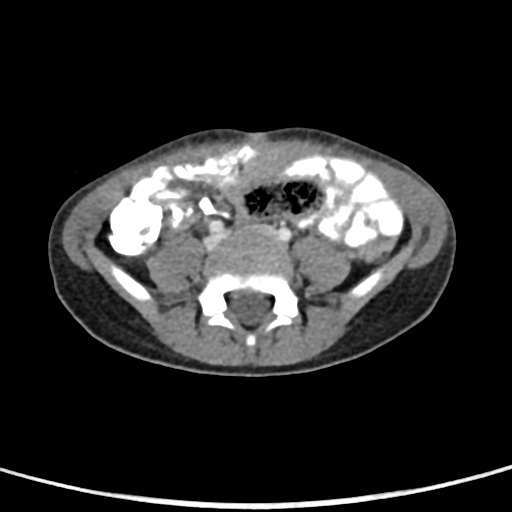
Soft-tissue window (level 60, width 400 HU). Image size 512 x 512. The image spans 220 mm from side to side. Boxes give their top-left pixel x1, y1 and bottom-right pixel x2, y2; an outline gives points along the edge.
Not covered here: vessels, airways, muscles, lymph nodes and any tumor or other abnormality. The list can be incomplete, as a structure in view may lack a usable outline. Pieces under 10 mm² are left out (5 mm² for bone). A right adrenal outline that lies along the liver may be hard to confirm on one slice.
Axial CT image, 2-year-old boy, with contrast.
On this slice:
Large bowel: outline [124, 197, 139, 204, 157, 205, 162, 210, 162, 223, 157, 239, 153, 250, 148, 253, 124, 255, 117, 252, 110, 243, 110, 216, 117, 203]; outline [288, 179, 314, 181, 323, 194, 321, 207, 316, 211, 302, 215, 273, 220, 254, 219, 243, 212, 239, 202, 248, 189, 258, 184]; x1=355 y1=236 x2=396 y2=261
Small bowel: outline [236, 144, 330, 154, 363, 165, 387, 186, 395, 198, 403, 216, 400, 233, 349, 248, 333, 243, 319, 233, 299, 229, 292, 220, 318, 212, 325, 202, 321, 186, 314, 179, 303, 177, 261, 181, 246, 188, 237, 205, 248, 219, 255, 221, 235, 230, 236, 210, 225, 196, 203, 181, 178, 178, 167, 187, 184, 187, 205, 195, 214, 206, 230, 212, 232, 217, 208, 215, 199, 220, 177, 245, 162, 245, 163, 208, 156, 203, 134, 201, 130, 193, 135, 183, 155, 167, 197, 160]
Bone: x1=112 y1=267 x2=149 y2=299; outline [226, 273, 243, 279, 253, 275, 265, 274, 280, 276, 286, 281, 297, 300, 297, 314, 290, 319, 290, 323, 276, 325, 268, 329, 268, 326, 278, 316, 273, 311, 275, 296, 247, 286, 225, 291, 222, 295, 226, 305, 222, 313, 232, 327, 210, 324, 208, 321, 211, 317, 204, 314, 199, 296, 211, 279]; x1=352 y1=272 x2=380 y2=295
Body surface (skin): outline [217, 127, 310, 127, 325, 130, 387, 154, 426, 180, 447, 206, 455, 231, 451, 273, 431, 311, 406, 332, 362, 356, 322, 369, 274, 376, 211, 375, 175, 369, 117, 351, 87, 332, 66, 309, 52, 280, 48, 244, 59, 209, 82, 186, 120, 164, 174, 138]